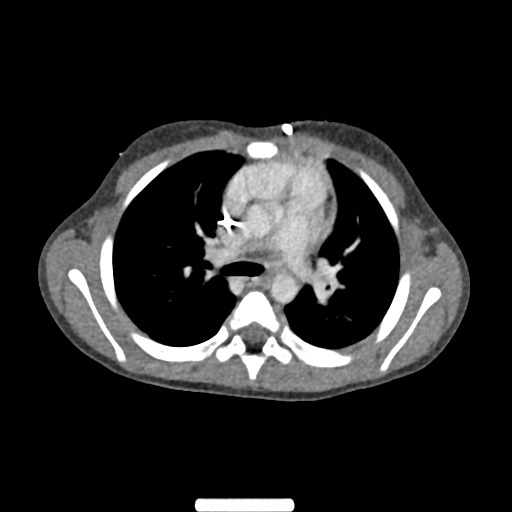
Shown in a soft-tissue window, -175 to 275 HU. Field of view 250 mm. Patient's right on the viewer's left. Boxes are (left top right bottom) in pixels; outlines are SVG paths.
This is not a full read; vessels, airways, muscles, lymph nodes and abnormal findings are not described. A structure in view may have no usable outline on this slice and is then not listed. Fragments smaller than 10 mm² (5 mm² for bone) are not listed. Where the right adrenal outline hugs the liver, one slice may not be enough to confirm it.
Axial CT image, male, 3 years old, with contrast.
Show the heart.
Outline M269 158H290L316 165L324 173L333 192L335 208L329 229L317 246L304 253L273 254L255 250L234 240L224 227L222 203L229 182L244 166Z; area 21.5 cm².
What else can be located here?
Vertebral canal: (242 322 266 343)
Right lung: outline M217 149L238 154L242 164L224 190L222 218L217 222L215 234L205 241L204 250L205 257L221 268L236 302L210 338L194 345H166L140 330L118 301L112 267L114 235L128 205L162 171L186 156Z; area 42.6 cm²
Left lung: outline M331 162L346 168L366 186L385 215L397 245V282L385 312L366 335L339 347H324L302 338L292 328L285 309L307 286L315 303L330 311L333 296L338 290L346 289L338 276L345 267V259L362 241L358 231L334 262L321 253L334 233L338 219V193L329 169Z; area 24.4 cm²
Esophagus: (245 276 271 289)
Bone: outline M71 270L79 271L85 279L93 305L111 337L121 349L124 356L123 359L121 360L117 357L112 342L102 330L87 299L69 277V272Z; outline M107 240L111 242V271L113 278L114 294L113 303L109 300L106 295L100 274V255L102 247Z; outline M162 163L165 165L164 167L127 201L128 195L136 183L147 172Z; outline M222 328H225L227 330V336L225 339L209 354L199 360L169 361L160 359L145 351L134 340V335H138L165 346L183 348L200 344L212 338Z; outline M236 336L239 337L242 341L244 346V353L248 356H262L264 354V345L268 339L272 337L279 346L290 353V358L287 362H282L273 355H266L257 373L252 378L248 372V369L242 357L239 354L235 353L225 360H220L217 357L216 352L220 348H225Z; outline M251 292L261 293L269 303L278 324L275 330H271L257 321H252L235 329L231 327L230 323L236 309L242 300Z; (248 142 276 157); outline M286 328L307 344L318 348L330 350L342 356H346L349 358V360L342 365L332 367H320L305 362L283 341L282 333Z; outline M364 174L367 175L387 197L397 219L395 225L391 222L382 205L365 181L363 177Z; outline M405 275L409 277V290L403 310L389 333L382 339H379L378 333L382 321L392 303L399 283Z; outline M431 288H436L439 291L438 298L423 313L404 343L393 355L388 365L385 368H383L382 365L384 361L392 349L412 325L426 293Z
Body surface (skin): outline M182 120H223L252 127L296 120H329L356 126L382 140L403 163L445 225L467 266V305L453 336L439 354L408 375L372 387L313 401H274L181 391L143 383L116 373L83 353L62 332L42 296L38 265L44 245L50 235L90 197L129 144L149 130Z